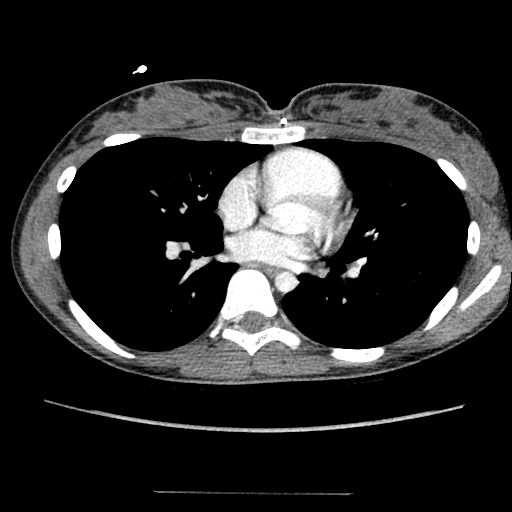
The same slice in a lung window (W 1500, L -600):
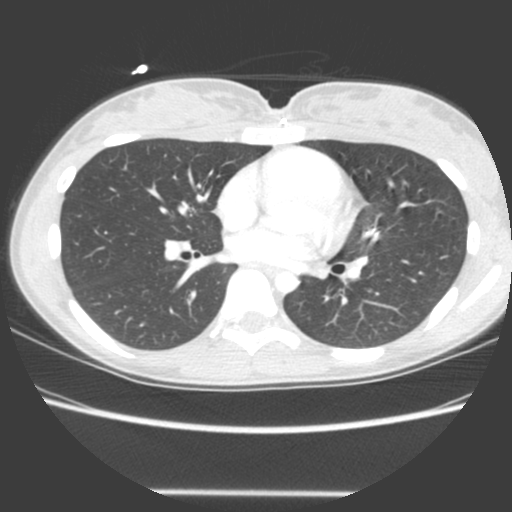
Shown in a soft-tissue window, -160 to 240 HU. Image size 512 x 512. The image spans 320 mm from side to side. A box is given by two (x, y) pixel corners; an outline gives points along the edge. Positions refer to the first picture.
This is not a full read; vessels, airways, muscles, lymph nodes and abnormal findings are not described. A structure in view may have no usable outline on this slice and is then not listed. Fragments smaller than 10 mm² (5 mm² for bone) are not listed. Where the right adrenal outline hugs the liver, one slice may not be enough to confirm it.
Axial CT image, female, 16 years old, IV and oral contrast given.
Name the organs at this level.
Vertebral canal, right lung, left lung, heart, esophagus, right breast and left breast.
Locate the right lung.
Outline (151, 138) (238, 142) (269, 147) (264, 155) (237, 171) (217, 198) (212, 211) (221, 223) (223, 246) (219, 251) (195, 257) (196, 250) (187, 239) (167, 239) (163, 244) (163, 255) (167, 260) (181, 260) (184, 252) (191, 254) (182, 260) (187, 266) (177, 281) (177, 287) (213, 262) (236, 266) (227, 280) (221, 306) (208, 325) (192, 339) (168, 349) (138, 349) (107, 333) (72, 294) (60, 259) (60, 211) (64, 193) (76, 173) (105, 148) with a hole (152, 187) (159, 194) (158, 198) (148, 191) with a hole (207, 191) (210, 193) (208, 198) (198, 202) (195, 196) with a hole (183, 201) (190, 207) (185, 216) (177, 210) with a hole (193, 290) (196, 296) (188, 304) (189, 293).
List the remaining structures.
Vertebral canal: (241, 312)-(263, 332)
Left lung: outline (307, 140) (372, 142) (412, 150) (434, 162) (463, 199) (467, 211) (463, 264) (455, 280) (425, 318) (392, 341) (372, 347) (329, 345) (301, 331) (284, 310) (284, 297) (298, 287) (303, 274) (323, 280) (332, 272) (329, 260) (344, 245) (358, 213) (368, 204) (346, 172) (325, 153) (304, 145) with a hole (374, 225) (380, 236) (374, 242) (370, 238) (362, 239) (361, 234) with a hole (360, 255) (368, 257) (360, 276) (343, 283) (337, 274) (342, 273) (345, 267) (338, 262) (352, 261)
Heart: outline (286, 147) (306, 148) (328, 158) (339, 171) (352, 205) (348, 229) (337, 248) (324, 259) (299, 266) (273, 265) (244, 254) (229, 237) (219, 210) (222, 194) (236, 175) (264, 156)
Esophagus: (261, 265)-(281, 276)
Right breast: outline (186, 79) (222, 80) (244, 86) (263, 99) (266, 114) (257, 120) (186, 129) (121, 130) (76, 147) (67, 143) (66, 137) (74, 127) (108, 101) (144, 86)
Left breast: outline (346, 83) (419, 92) (464, 116) (478, 129) (495, 156) (503, 184) (501, 197) (497, 201) (482, 197) (452, 158) (426, 145) (348, 125) (301, 120) (290, 115) (290, 103) (299, 93) (317, 86)
Bone: (47, 224)-(60, 258); (57, 166)-(75, 191); outline (70, 301) (73, 301) (120, 349) (131, 354) (133, 357) (126, 357) (109, 350) (94, 339) (76, 319) (70, 308); (104, 133)-(139, 145); (211, 324)-(220, 336); (221, 270)-(276, 319); outline (269, 327) (278, 327) (293, 334) (298, 338) (298, 343) (293, 347) (278, 339) (270, 340) (259, 347) (251, 355) (242, 346) (233, 340) (225, 338) (222, 335) (223, 331) (227, 328) (234, 329) (243, 333) (244, 332) (248, 334) (253, 334); (242, 126)-(304, 144); (332, 348)-(383, 362); outline (452, 288) (455, 288) (457, 290) (456, 299) (453, 305) (436, 324) (426, 329) (432, 311); outline (439, 159) (449, 162) (462, 175) (466, 184) (464, 189) (460, 188) (441, 168) (438, 163); outline (495, 266) (500, 267) (500, 272) (493, 285) (472, 303) (462, 309) (460, 307) (462, 303); (467, 222)-(480, 253)
Body surface (skin): outline (190, 78) (240, 84) (273, 106) (282, 106) (302, 91) (320, 84) (383, 84) (427, 94) (459, 112) (482, 133) (502, 174) (511, 239) (510, 297) (504, 308) (481, 331) (440, 355) (396, 371) (355, 379) (254, 385) (173, 383) (120, 371) (85, 353) (38, 312) (16, 279) (10, 243) (20, 202) (55, 146) (95, 108) (140, 86)